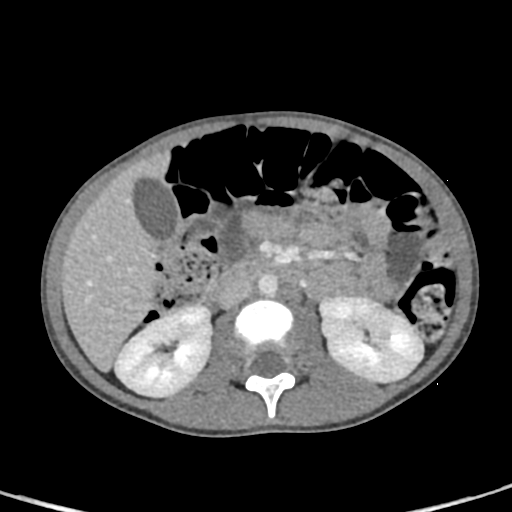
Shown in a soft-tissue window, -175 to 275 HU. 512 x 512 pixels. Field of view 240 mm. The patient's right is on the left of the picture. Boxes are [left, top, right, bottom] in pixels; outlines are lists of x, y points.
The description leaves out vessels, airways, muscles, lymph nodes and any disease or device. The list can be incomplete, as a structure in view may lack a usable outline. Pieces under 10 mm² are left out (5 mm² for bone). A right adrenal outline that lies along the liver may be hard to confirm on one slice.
Transverse CT slice, 6-year-old girl, with contrast.
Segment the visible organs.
| Organ or tissue | Where |
|---|---|
| Liver | outline 163,150 166,158 161,175 137,174 131,180 128,192 133,219 152,245 148,259 147,305 139,321 120,343 109,369 102,372 79,345 66,317 61,293 64,251 74,224 92,199 124,169 |
| Gallbladder | outline 141,175 153,176 165,183 176,202 179,213 179,226 177,233 169,241 158,242 151,239 142,230 134,215 131,204 131,189 134,180 |
| Duodenum | outline 245,260 262,260 284,265 296,261 301,262 305,268 304,278 300,284 292,286 284,283 275,273 264,273 255,278 240,276 223,286 218,291 215,300 211,301 208,294 220,275 230,266 |
| Small intestine | outline 178,142 183,142 178,169 180,182 203,189 215,204 227,210 235,210 270,189 297,195 300,206 326,224 336,224 350,211 349,188 358,178 388,222 418,222 423,226 426,244 414,273 388,302 352,294 331,295 317,300 305,280 307,262 327,259 360,263 362,258 355,250 264,239 258,247 260,258 243,258 226,265 223,237 218,230 206,226 181,227 178,202 163,177 168,149 |
| Large intestine | outline 189,228 211,229 219,234 223,269 208,288 201,303 183,306 162,315 124,341 148,308 150,259 154,245 170,242 180,230; outline 242,122 310,128 365,144 389,156 418,181 435,212 457,274 454,306 439,340 427,343 393,305 424,256 428,241 426,229 420,221 389,221 359,177 355,177 348,186 347,213 334,223 326,222 303,206 301,197 296,193 266,188 252,199 229,209 216,203 204,188 181,181 180,166 189,138 |
| Right kidney | outline 192,306 203,306 212,314 211,350 201,371 186,386 164,397 141,395 123,384 113,369 123,345 149,324 |
| Left kidney | outline 337,296 368,298 398,313 423,343 424,353 418,365 401,379 387,383 364,379 341,366 328,351 319,310 322,301 |
| Bones | outline 259,300 277,302 290,311 292,317 291,326 283,335 281,341 267,339 251,345 237,332 236,318 242,309; outline 284,372 294,377 294,384 290,388 286,388 281,392 275,403 274,415 270,417 268,415 268,407 262,395 257,391 249,390 245,386 245,383 248,378 252,375 257,375 263,378 273,378 |
| Skin surface | outline 269,112 314,114 361,128 409,152 445,184 467,219 477,255 477,307 465,343 445,370 413,396 368,421 331,431 196,436 161,427 106,403 68,372 46,331 41,307 41,269 46,245 58,217 75,192 92,175 156,134 197,120 |